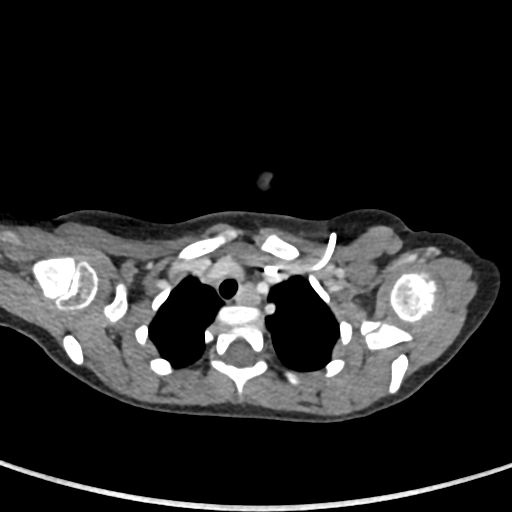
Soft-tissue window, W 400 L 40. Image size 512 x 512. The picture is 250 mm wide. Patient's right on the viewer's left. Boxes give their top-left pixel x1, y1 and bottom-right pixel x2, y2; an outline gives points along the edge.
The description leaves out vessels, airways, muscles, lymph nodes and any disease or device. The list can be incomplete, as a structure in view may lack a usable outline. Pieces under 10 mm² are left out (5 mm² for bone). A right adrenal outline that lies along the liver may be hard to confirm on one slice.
Pediatric CT, axial slice, girl, 5 years old, with contrast.
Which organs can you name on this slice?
Spinal canal, right lung, left lung and esophagus.
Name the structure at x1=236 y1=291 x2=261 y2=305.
Esophagus.
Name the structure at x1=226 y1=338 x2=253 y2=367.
Spinal canal.
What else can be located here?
- Right lung: outline [187, 278, 193, 278, 211, 288, 221, 304, 212, 320, 203, 329, 203, 348, 199, 356, 189, 363, 174, 366, 163, 356, 150, 336, 150, 325, 172, 291]; 9.5 cm²
- Left lung: outline [293, 277, 300, 277, 308, 283, 337, 323, 339, 331, 329, 353, 329, 360, 317, 369, 300, 371, 286, 365, 276, 352, 272, 333, 266, 323, 266, 319, 276, 311, 276, 304, 268, 298, 270, 291]; 11.6 cm²
- Bones: outline [59, 258, 70, 258, 75, 265, 86, 260, 98, 273, 100, 286, 92, 298, 91, 305, 83, 311, 74, 313, 65, 308, 58, 309, 55, 306, 55, 302, 44, 293, 34, 272, 34, 267, 39, 262]; x1=64 y1=336 x2=82 y2=362; x1=105 y1=286 x2=126 y2=320; x1=136 y1=326 x2=147 y2=342; x1=151 y1=359 x2=169 y2=373; x1=152 y1=289 x2=168 y2=308; outline [217, 237, 221, 237, 223, 240, 211, 251, 190, 259, 181, 256, 181, 252, 191, 244, 201, 240, 207, 240]; outline [214, 362, 221, 362, 228, 366, 236, 368, 250, 368, 259, 362, 262, 362, 265, 365, 265, 368, 262, 372, 247, 379, 239, 388, 227, 374, 220, 371, 214, 366]; outline [235, 306, 253, 308, 256, 310, 256, 316, 248, 322, 248, 325, 257, 329, 260, 332, 262, 338, 262, 346, 260, 349, 256, 350, 243, 336, 238, 335, 228, 344, 223, 352, 221, 353, 217, 350, 216, 346, 218, 338, 222, 334, 230, 333, 236, 327, 234, 324, 222, 320, 220, 317, 220, 312, 224, 308]; x1=263 y1=236 x2=297 y2=259; x1=310 y1=277 x2=328 y2=300; x1=327 y1=360 x2=343 y2=375; x1=340 y1=323 x2=351 y2=342; x1=362 y1=322 x2=409 y2=349; x1=390 y1=356 x2=407 y2=391; x1=391 y1=274 x2=434 y2=321
- Skin surface: outline [249, 209, 268, 209, 303, 218, 324, 218, 359, 209, 387, 212, 414, 228, 448, 234, 472, 247, 495, 267, 499, 277, 497, 295, 483, 321, 457, 353, 409, 397, 363, 417, 326, 423, 188, 415, 130, 405, 86, 385, 61, 368, 31, 340, 1, 327, 1, 211, 50, 218, 80, 210, 104, 210, 172, 222, 215, 212]